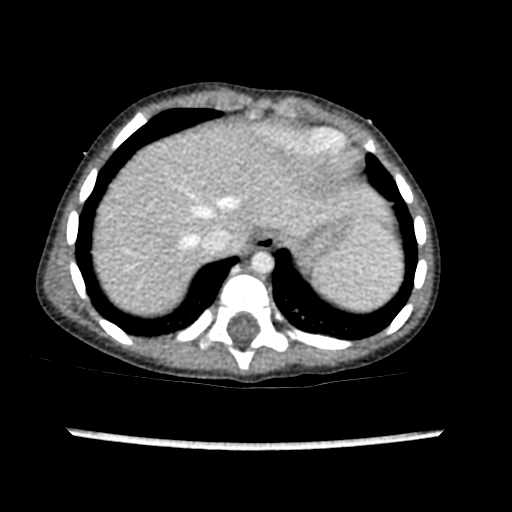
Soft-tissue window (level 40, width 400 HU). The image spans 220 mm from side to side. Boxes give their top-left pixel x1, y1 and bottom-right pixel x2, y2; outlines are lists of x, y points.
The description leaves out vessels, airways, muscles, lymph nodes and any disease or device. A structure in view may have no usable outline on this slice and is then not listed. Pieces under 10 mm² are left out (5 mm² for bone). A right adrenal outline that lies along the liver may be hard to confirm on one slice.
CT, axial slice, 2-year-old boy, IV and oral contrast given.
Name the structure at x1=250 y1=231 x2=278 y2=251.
Esophagus.
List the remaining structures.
- Right lung: outline [176, 108, 206, 108, 219, 115, 143, 145, 117, 171, 98, 202, 92, 221, 89, 253, 95, 279, 101, 293, 119, 311, 141, 319, 156, 319, 171, 314, 180, 306, 196, 274, 204, 266, 226, 258, 235, 258, 236, 261, 229, 268, 211, 304, 192, 321, 167, 332, 136, 334, 105, 317, 92, 300, 76, 259, 80, 216, 100, 170, 113, 153, 154, 116]
- Liver: outline [225, 119, 247, 121, 288, 165, 312, 180, 330, 187, 355, 182, 366, 184, 385, 202, 391, 220, 387, 222, 361, 211, 348, 210, 315, 223, 298, 236, 283, 230, 256, 227, 236, 252, 201, 262, 189, 277, 180, 298, 169, 309, 153, 315, 123, 309, 104, 289, 93, 258, 96, 217, 108, 188, 124, 166, 145, 147]
- Spinal canal: outline [238, 315, 251, 316, 257, 322, 257, 335, 250, 341, 240, 342, 235, 340, 226, 328, 233, 317]
- Heart: outline [258, 123, 332, 128, 359, 149, 363, 156, 363, 166, 359, 171, 343, 177, 332, 185, 323, 183, 287, 162, 258, 133, 255, 128]
- Left lung: outline [369, 155, 373, 156, 390, 176, 407, 210, 415, 239, 415, 265, 407, 296, 391, 320, 373, 333, 353, 337, 346, 325, 332, 327, 330, 317, 326, 313, 309, 322, 298, 307, 290, 311, 295, 317, 284, 313, 274, 298, 273, 275, 276, 255, 284, 250, 291, 271, 317, 305, 321, 303, 330, 310, 354, 317, 373, 317, 399, 294, 407, 273, 404, 234, 395, 208, 396, 202, 380, 191, 370, 178, 366, 163]
- Stomach: outline [346, 214, 353, 217, 353, 225, 348, 235, 338, 245, 319, 256, 309, 267, 301, 266, 297, 260, 297, 256, 308, 233, 319, 224, 336, 216]
- Spleen: outline [360, 216, 394, 235, 401, 250, 402, 275, 397, 289, 386, 301, 368, 310, 355, 311, 334, 303, 322, 294, 312, 281, 312, 268, 319, 258, 347, 240]
- Bones: x1=66 y1=211 x2=77 y2=244; x1=70 y1=263 x2=85 y2=297; x1=79 y1=169 x2=96 y2=201; x1=100 y1=320 x2=131 y2=344; outline [138, 113, 140, 113, 144, 117, 145, 122, 133, 131, 116, 147, 113, 147, 114, 140, 118, 134]; x1=178 y1=310 x2=211 y2=341; outline [236, 276, 247, 276, 262, 283, 268, 298, 266, 306, 269, 308, 271, 325, 277, 333, 283, 335, 287, 340, 287, 346, 284, 350, 279, 351, 267, 345, 257, 347, 251, 345, 261, 329, 257, 319, 245, 310, 237, 311, 227, 322, 226, 332, 231, 340, 230, 344, 215, 340, 206, 349, 200, 349, 200, 340, 210, 332, 216, 322, 219, 309, 225, 306, 221, 298, 224, 287, 230, 279]; x1=230 y1=348 x2=253 y2=368; outline [296, 330, 307, 334, 320, 335, 345, 341, 348, 342, 349, 345, 341, 349, 319, 348, 297, 338, 292, 338, 288, 333, 294, 333]; x1=387 y1=304 x2=412 y2=333; x1=396 y1=174 x2=412 y2=202; x1=414 y1=216 x2=426 y2=244; x1=414 y1=260 x2=426 y2=288
- Skin surface: outline [201, 82, 313, 94, 362, 116, 383, 135, 427, 204, 439, 250, 439, 282, 435, 301, 423, 325, 405, 344, 374, 363, 334, 374, 253, 383, 193, 379, 155, 373, 120, 361, 76, 338, 48, 315, 36, 288, 38, 265, 56, 210, 80, 162, 104, 129, 136, 102, 165, 90]